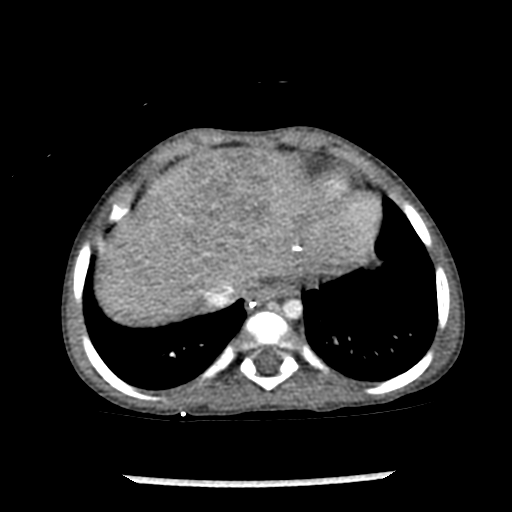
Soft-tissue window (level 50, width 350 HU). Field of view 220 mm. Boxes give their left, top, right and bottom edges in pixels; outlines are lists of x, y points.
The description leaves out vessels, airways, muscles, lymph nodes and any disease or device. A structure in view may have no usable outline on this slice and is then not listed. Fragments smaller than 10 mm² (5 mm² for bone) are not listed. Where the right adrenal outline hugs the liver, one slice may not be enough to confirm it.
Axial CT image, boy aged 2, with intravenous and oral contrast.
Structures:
- Spinal canal: left=254, top=348, right=280, bottom=370
- Right lung: outline (90, 273) (97, 305) (106, 317) (121, 326) (166, 326) (217, 312) (240, 300) (245, 318) (211, 363) (192, 379) (165, 389) (138, 387) (120, 378) (92, 343) (83, 309)
- Left lung: outline (384, 198) (392, 201) (405, 215) (431, 260) (435, 273) (437, 325) (429, 347) (416, 363) (388, 379) (371, 381) (345, 375) (330, 366) (312, 348) (306, 338) (302, 295) (356, 271) (372, 271) (382, 265) (383, 260) (378, 256) (376, 247) (384, 217)
- Heart: outline (333, 168) (357, 177) (377, 196) (381, 204) (381, 223) (365, 257) (341, 271) (321, 272) (301, 256) (301, 207) (310, 182) (322, 170)
- Esophagus: left=245, top=293, right=261, bottom=310
- Liver: outline (230, 147) (291, 152) (305, 165) (309, 180) (299, 205) (298, 254) (315, 273) (265, 285) (216, 309) (172, 321) (132, 325) (112, 317) (100, 304) (96, 287) (98, 260) (105, 239) (150, 185) (173, 164) (200, 152)
- Bones: left=74, top=246, right=89, bottom=298; outline (84, 338) (86, 338) (89, 341) (102, 362) (118, 379) (135, 392) (150, 398) (147, 399) (129, 395) (114, 387) (108, 382) (90, 361) (84, 347); left=111, top=205, right=126, bottom=219; outline (229, 347) (231, 349) (232, 357) (228, 363) (211, 375) (205, 375) (216, 364); outline (287, 356) (293, 359) (297, 365) (297, 368) (286, 378) (270, 389) (267, 389) (254, 381) (241, 370) (242, 363) (248, 358) (255, 368) (255, 376) (261, 378) (276, 377) (282, 373) (280, 368) (284, 359); left=243, top=343, right=252, bottom=348; left=247, top=312, right=286, bottom=343; left=279, top=341, right=291, bottom=347; left=304, top=347, right=322, bottom=367; outline (429, 354) (431, 356) (429, 363) (416, 378) (400, 387) (382, 393) (371, 393) (368, 391) (370, 389) (377, 388) (382, 384) (405, 373); left=405, top=205, right=430, bottom=244; left=437, top=269, right=449, bottom=325
- Skin surface: outline (286, 126) (319, 128) (360, 146) (386, 164) (425, 209) (449, 251) (463, 298) (463, 339) (451, 366) (430, 385) (404, 397) (377, 405) (315, 413) (193, 415) (180, 412) (156, 415) (127, 409) (99, 395) (74, 368) (62, 331) (62, 294) (68, 259) (76, 235) (98, 199) (137, 158) (180, 132) (194, 128) (257, 131)